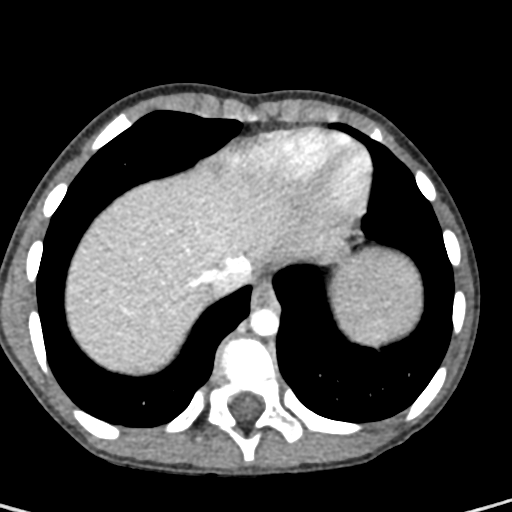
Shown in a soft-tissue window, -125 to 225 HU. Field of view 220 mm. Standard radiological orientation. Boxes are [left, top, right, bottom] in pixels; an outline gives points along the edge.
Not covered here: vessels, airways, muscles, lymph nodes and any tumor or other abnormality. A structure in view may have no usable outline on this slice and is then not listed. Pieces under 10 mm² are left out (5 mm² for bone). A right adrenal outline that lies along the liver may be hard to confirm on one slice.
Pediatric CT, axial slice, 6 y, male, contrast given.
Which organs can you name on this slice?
Spinal canal, right lung, left lung, heart, esophagus, liver and spleen.
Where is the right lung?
Outline 153,112 180,112 204,120 234,120 240,127 213,151 185,167 130,185 112,197 89,220 69,256 63,276 61,310 67,335 79,353 102,372 144,380 158,376 176,363 196,325 215,304 248,287 249,309 215,346 207,378 174,417 156,425 125,425 83,409 54,374 40,318 38,273 52,217 76,177 109,142; 40.1 cm².
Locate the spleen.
Outline 373,308 382,308 391,314 393,320 393,334 391,339 386,343 375,345 360,343 350,337 338,322 338,318 340,316 355,314; 3.0 cm².
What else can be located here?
- Spinal canal: outline 243,392 255,395 261,401 262,404 261,414 257,418 248,422 241,421 236,418 232,413 230,406 232,399 237,394
- Left lung: outline 343,127 356,130 380,144 409,171 433,211 453,279 451,331 437,368 408,405 392,415 369,421 333,419 309,408 286,380 278,362 282,304 276,294 274,279 285,270 306,269 317,282 323,308 342,340 376,354 383,354 409,340 417,332 426,313 426,282 418,262 402,247 366,234 365,223 370,218 368,209 374,193 376,166 367,145; 39.7 cm²
- Heart: outline 300,127 328,129 350,136 364,147 369,156 369,185 361,213 346,231 327,241 309,242 297,237 249,187 229,172 225,164 229,151 250,136; 22.1 cm²
- Esophagus: [251, 283, 273, 304]
- Liver: outline 202,167 214,172 227,172 252,192 290,234 304,243 317,245 343,238 351,254 379,247 405,256 415,267 421,287 421,308 411,328 395,337 393,314 383,306 337,316 330,298 330,282 338,267 335,262 307,259 259,262 242,254 225,257 216,267 205,269 186,284 209,284 212,297 187,328 173,356 163,365 136,374 105,366 89,356 74,338 66,316 68,276 84,235 112,203 130,190; 63.2 cm²
- Bones: [26, 241, 42, 281]; outline 32,312 35,312 37,314 41,327 43,346 45,352 45,371 42,369 37,360 31,341 29,331 29,317; [43, 184, 66, 216]; outline 75,411 81,411 114,427 118,431 117,436 115,438 109,439 101,438 94,435 78,421 74,415; [92, 114, 130, 149]; outline 199,391 202,395 203,406 195,418 187,427 182,430 173,432 168,431 168,425 188,407 195,394; outline 240,339 255,340 265,348 272,361 279,404 299,424 302,431 297,439 289,442 281,431 271,425 256,426 266,408 264,398 251,390 240,389 228,397 226,406 235,422 230,427 234,432 246,440 259,435 251,460 244,458 241,447 226,430 209,420 212,392 231,382 222,364 224,350 231,341; outline 289,389 304,407 318,416 330,420 354,424 359,427 358,429 345,434 321,432 310,429 285,404 285,393; [371, 129, 381, 140]; outline 441,368 445,370 445,377 441,387 431,401 420,413 415,417 408,419 407,417 413,404 427,387 438,370; [416, 171, 435, 200]; [444, 230, 460, 264]; [453, 292, 465, 331]
- Skin surface: outline 178,83 208,84 247,92 314,90 363,104 387,119 411,142 453,200 471,242 479,281 479,314 471,351 457,385 441,409 410,437 375,459 340,471 277,477 177,475 116,465 93,455 75,440 1,356 1,250 37,185 67,145 109,106 141,90